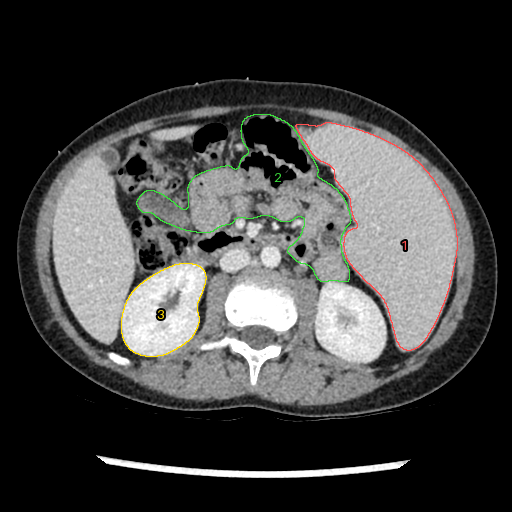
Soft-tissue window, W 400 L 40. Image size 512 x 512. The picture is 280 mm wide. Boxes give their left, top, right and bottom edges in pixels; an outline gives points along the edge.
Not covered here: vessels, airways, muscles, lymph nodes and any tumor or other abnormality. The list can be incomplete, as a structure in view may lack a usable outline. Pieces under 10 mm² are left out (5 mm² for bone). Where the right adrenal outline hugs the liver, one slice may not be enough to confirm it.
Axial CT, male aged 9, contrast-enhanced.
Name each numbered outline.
1: spleen
2: small bowel
3: right kidney
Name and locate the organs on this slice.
Liver at outline (93, 155) (112, 176) (115, 202) (135, 262) (116, 334) (110, 343) (93, 337) (74, 314) (62, 291) (53, 251) (54, 218) (62, 193) (76, 170); left=153, top=126, right=196, bottom=138. The gallbladder is at left=97, top=146, right=118, bottom=167. The large bowel is at outline (142, 137) (155, 138) (162, 142) (165, 161) (183, 176) (183, 184) (187, 195) (185, 206) (181, 206) (170, 196) (151, 187) (143, 187) (133, 192) (127, 192) (121, 188) (116, 170) (125, 158) (130, 143); left=130, top=214, right=190, bottom=274; left=191, top=121, right=230, bottom=162. Right kidney at outline (179, 263) (196, 264) (206, 276) (197, 303) (199, 322) (194, 334) (184, 344) (163, 355) (145, 356) (133, 352) (125, 344) (121, 333) (121, 317) (126, 300) (144, 280). Small bowel at outline (253, 114) (270, 114) (291, 125) (313, 158) (317, 175) (344, 198) (351, 220) (340, 243) (349, 269) (348, 281) (320, 281) (308, 265) (296, 261) (287, 252) (302, 231) (304, 219) (300, 216) (290, 221) (280, 221) (268, 215) (238, 217) (213, 231) (196, 232) (166, 223) (138, 208) (136, 201) (139, 196) (146, 190) (154, 190) (185, 209) (188, 206) (187, 187) (195, 175) (225, 165) (237, 168) (248, 152) (241, 138) (241, 124) (244, 118). Duodenum: outline (223, 227) (227, 227) (235, 232) (251, 237) (290, 233) (294, 236) (294, 239) (284, 249) (276, 245) (265, 245) (253, 252) (246, 247) (235, 246) (222, 253) (206, 266) (190, 261) (189, 256) (193, 240) (201, 234) (211, 234). Vertebral canal: left=241, top=325, right=276, bottom=349. Spleen: outline (325, 122) (368, 132) (407, 152) (433, 178) (451, 210) (457, 250) (449, 288) (433, 327) (414, 349) (406, 350) (399, 346) (384, 300) (347, 260) (344, 236) (357, 226) (350, 199) (335, 180) (334, 170) (311, 153) (295, 126) (316, 126). Left kidney at outline (327, 282) (344, 283) (362, 291) (380, 311) (386, 326) (386, 341) (380, 355) (374, 361) (345, 361) (328, 352) (319, 343) (315, 334) (315, 315) (320, 290). Bone at left=111, top=354, right=126, bottom=363; outline (225, 338) (233, 338) (244, 342) (254, 350) (261, 350) (268, 346) (277, 346) (279, 348) (279, 353) (274, 357) (268, 358) (262, 363) (259, 368) (256, 380) (252, 382) (250, 378) (250, 367) (247, 360) (228, 344) (213, 346) (209, 348) (204, 347) (206, 344) (220, 342); outline (241, 284) (255, 285) (261, 289) (276, 289) (288, 296) (295, 308) (295, 321) (283, 331) (278, 331) (258, 323) (247, 325) (235, 325) (232, 323) (226, 315) (225, 304) (231, 291). Body surface (skin): outline (234, 78) (323, 84) (374, 100) (415, 125) (447, 157) (471, 188) (487, 218) (495, 246) (495, 306) (488, 331) (474, 356) (436, 391) (390, 411) (337, 419) (312, 419) (256, 408) (213, 411) (165, 409) (126, 399) (91, 381) (62, 360) (37, 331) (20, 286) (17, 241) (24, 206) (46, 167) (79, 134) (135, 100) (168, 88).